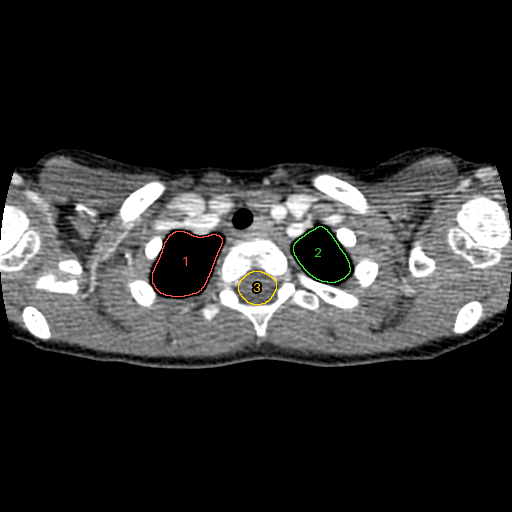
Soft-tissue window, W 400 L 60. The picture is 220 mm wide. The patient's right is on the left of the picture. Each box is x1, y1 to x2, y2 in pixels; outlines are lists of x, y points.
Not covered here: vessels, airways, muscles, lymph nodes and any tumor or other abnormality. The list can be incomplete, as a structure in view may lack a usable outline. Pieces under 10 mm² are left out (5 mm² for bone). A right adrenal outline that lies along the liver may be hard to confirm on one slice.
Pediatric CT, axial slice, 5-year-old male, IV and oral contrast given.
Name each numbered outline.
1: right lung
2: left lung
3: spinal canal
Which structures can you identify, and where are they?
| Label | Position |
|---|---|
| Right lung | outline [175, 231, 184, 231, 198, 237, 216, 234, 222, 238, 221, 246, 204, 286, 198, 292, 184, 296, 160, 293, 152, 283, 152, 272, 164, 242] |
| Spinal canal | x1=238 y1=271 x2=276 y2=304 |
| Esophagus | x1=254 y1=216 x2=272 y2=229 |
| Left lung | x1=293 y1=226 x2=350 y2=282 |
| Bones | x1=0 y1=206 x2=39 y2=271; x1=23 y1=306 x2=50 y2=338; x1=36 y1=274 x2=77 y2=294; x1=59 y1=260 x2=81 y2=274; outline [152, 182, 157, 182, 163, 187, 161, 193, 135, 219, 124, 222, 120, 214, 120, 210, 126, 199, 140, 188]; x1=129 y1=280 x2=154 y2=306; x1=145 y1=236 x2=161 y2=259; x1=204 y1=307 x2=217 y2=318; outline [285, 283, 293, 284, 296, 291, 302, 290, 310, 295, 314, 295, 318, 301, 317, 307, 314, 309, 304, 307, 293, 301, 294, 297, 292, 294, 290, 295, 271, 314, 267, 320, 263, 335, 259, 335, 257, 333, 254, 323, 241, 311, 227, 306, 221, 302, 220, 293, 226, 287, 228, 287, 235, 294, 240, 304, 245, 306, 268, 306, 273, 304, 278, 299, 278, 290]; x1=222 y1=238 x2=286 y2=283; outline [300, 276, 304, 276, 315, 282, 336, 288, 350, 294, 356, 298, 357, 304, 351, 308, 342, 308, 329, 303, 312, 289, 305, 286, 301, 282]; outline [323, 175, 334, 177, 354, 187, 365, 200, 367, 206, 365, 212, 357, 212, 351, 206, 329, 196, 320, 190, 315, 185, 315, 180, 319, 176]; x1=337 y1=227 x2=355 y2=246; x1=355 y1=259 x2=377 y2=286; x1=409 y1=246 x2=435 y2=276; outline [477, 197, 484, 197, 496, 202, 504, 213, 508, 227, 508, 241, 500, 248, 494, 247, 492, 249, 498, 250, 499, 260, 485, 267, 474, 267, 461, 253, 457, 253, 448, 241, 448, 234, 451, 229, 463, 230, 456, 218, 462, 206]; x1=454 y1=301 x2=482 y2=332 |
| Skin surface | outline [423, 147, 445, 150, 489, 166, 510, 206, 510, 304, 491, 332, 448, 353, 421, 360, 339, 367, 258, 360, 208, 368, 154, 368, 86, 359, 36, 347, 17, 335, 1, 305, 1, 205, 15, 176, 52, 152, 86, 150, 127, 162, 167, 168, 251, 168, 286, 162, 357, 167] |